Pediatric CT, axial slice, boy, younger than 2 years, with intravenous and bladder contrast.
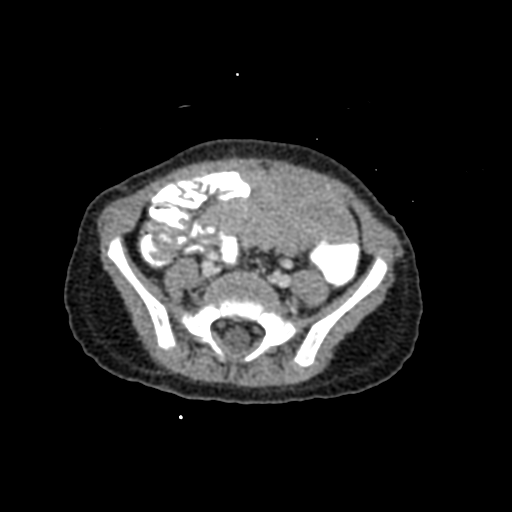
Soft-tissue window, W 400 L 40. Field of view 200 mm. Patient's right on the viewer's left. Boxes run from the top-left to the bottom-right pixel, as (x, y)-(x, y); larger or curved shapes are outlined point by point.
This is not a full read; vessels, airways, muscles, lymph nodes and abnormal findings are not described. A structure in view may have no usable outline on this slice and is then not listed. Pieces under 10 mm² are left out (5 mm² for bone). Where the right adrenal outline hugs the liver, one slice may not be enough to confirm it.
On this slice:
Small intestine at outline (249, 166) (275, 168) (321, 184) (344, 202) (355, 220) (359, 238) (352, 241) (322, 238) (294, 254) (246, 253) (240, 248) (234, 233) (220, 228) (215, 245) (196, 255) (175, 254) (161, 244) (156, 235) (158, 227) (146, 216) (148, 201) (158, 189) (170, 182) (200, 174). Large intestine: outline (145, 220) (148, 220) (155, 225) (155, 235) (158, 242) (164, 249) (174, 256) (174, 259) (169, 264) (163, 267) (154, 268) (149, 266) (141, 258) (136, 248) (136, 234) (140, 224); outline (220, 230) (228, 234) (234, 235) (238, 240) (238, 264) (231, 269) (225, 267) (222, 263) (217, 239) (218, 232); outline (322, 240) (329, 240) (341, 244) (348, 242) (359, 243) (359, 263) (353, 279) (348, 284) (341, 287) (331, 286) (308, 259) (308, 253). Bones: outline (116, 238) (119, 240) (127, 264) (136, 279) (164, 307) (167, 314) (169, 328) (173, 337) (174, 344) (172, 346) (165, 348) (158, 344) (158, 337) (154, 322) (145, 302) (134, 286) (108, 255) (110, 244); outline (225, 301) (258, 304) (263, 312) (268, 314) (273, 313) (283, 322) (290, 323) (295, 331) (285, 341) (277, 345) (271, 345) (252, 359) (246, 360) (246, 357) (257, 349) (262, 342) (266, 334) (265, 328) (257, 320) (236, 313) (221, 315) (209, 326) (211, 338) (221, 351) (221, 353) (218, 353) (207, 341) (193, 334) (186, 327) (182, 319) (184, 316) (193, 317) (210, 305) (219, 309); outline (378, 258) (386, 265) (386, 270) (379, 283) (344, 312) (333, 324) (323, 338) (315, 353) (313, 361) (309, 365) (302, 366) (296, 362) (294, 359) (312, 326) (338, 309) (354, 294) (368, 276). Skin surface at outline (232, 138) (290, 142) (334, 158) (368, 186) (403, 229) (418, 272) (421, 320) (409, 356) (389, 378) (362, 391) (325, 398) (267, 404) (202, 400) (122, 378) (100, 366) (77, 341) (65, 305) (65, 280) (82, 219) (93, 200) (120, 181) (188, 147) (209, 140).